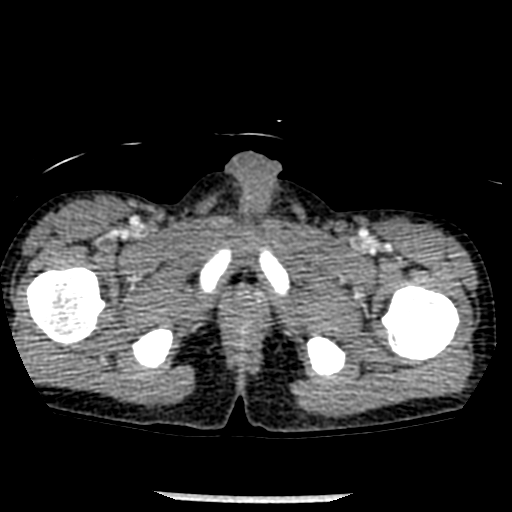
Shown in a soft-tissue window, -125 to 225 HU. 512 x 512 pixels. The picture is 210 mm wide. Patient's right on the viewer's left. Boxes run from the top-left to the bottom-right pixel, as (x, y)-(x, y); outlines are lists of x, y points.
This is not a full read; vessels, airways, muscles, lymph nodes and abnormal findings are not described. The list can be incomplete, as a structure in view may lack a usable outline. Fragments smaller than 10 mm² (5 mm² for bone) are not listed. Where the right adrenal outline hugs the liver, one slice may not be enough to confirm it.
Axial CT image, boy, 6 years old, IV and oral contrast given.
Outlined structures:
The upper right femur is at outline (72, 268) (89, 270) (95, 275) (103, 307) (88, 334) (71, 342) (61, 342) (49, 336) (36, 321) (28, 291) (32, 281) (40, 274). Rectum at (232, 309)-(254, 337). The upper left femur is at outline (407, 286) (445, 296) (452, 304) (457, 317) (456, 327) (448, 342) (439, 351) (426, 358) (410, 358) (398, 354) (389, 343) (389, 334) (382, 320) (394, 294). Remaining bones: outline (156, 329) (169, 330) (172, 335) (172, 340) (164, 360) (155, 367) (149, 367) (141, 364) (137, 360) (133, 353) (132, 346) (141, 337); outline (224, 249) (228, 250) (230, 254) (227, 266) (218, 278) (213, 289) (211, 291) (205, 291) (201, 284) (201, 271) (205, 265) (220, 250); outline (265, 250) (268, 251) (277, 260) (287, 274) (288, 287) (283, 294) (277, 292) (274, 289) (274, 287) (261, 268) (260, 255); outline (317, 336) (329, 340) (344, 354) (343, 366) (338, 371) (328, 376) (324, 374) (319, 374) (313, 369) (308, 354) (307, 343) (312, 338). Body surface (skin) at outline (247, 151) (267, 156) (292, 180) (339, 208) (393, 208) (424, 212) (449, 221) (471, 240) (490, 280) (496, 333) (487, 363) (460, 405) (432, 417) (382, 426) (276, 433) (241, 419) (211, 430) (122, 427) (70, 417) (49, 404) (21, 357) (1, 306) (4, 302) (1, 253) (23, 223) (43, 203) (71, 191) (116, 190) (155, 200) (169, 200) (234, 156).